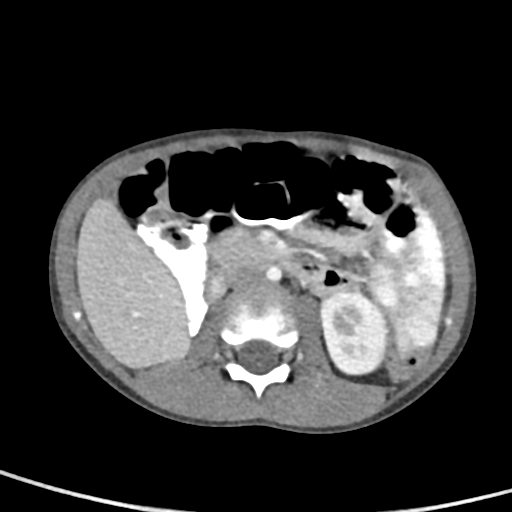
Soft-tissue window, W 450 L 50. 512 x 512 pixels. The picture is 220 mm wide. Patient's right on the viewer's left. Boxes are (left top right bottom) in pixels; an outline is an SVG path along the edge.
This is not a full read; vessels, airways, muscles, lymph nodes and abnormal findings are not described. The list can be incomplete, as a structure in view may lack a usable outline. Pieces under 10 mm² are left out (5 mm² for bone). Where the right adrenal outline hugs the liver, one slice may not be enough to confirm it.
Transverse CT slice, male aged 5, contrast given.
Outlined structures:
Liver at outline M100 197L111 203L135 236L172 276L181 297L188 338V349L183 357L149 367L132 368L116 359L96 335L80 296L77 250L84 219Z. The gallbladder is at (106 183 116 202). Large intestine: outline M280 139L293 141L300 150L298 160L286 176L280 181L252 184L236 197L228 212L208 216V268L204 284L208 312L192 338L188 333L184 301L176 278L120 211V182L136 166L163 154Z; (385 350 429 382). Duodenum: outline M235 228H243L247 233L246 235L235 240L227 248L225 254L231 267V278L229 285L219 301L210 303L206 296L207 281L210 271L209 241Z; (277 258 322 281). Small intestine at outline M306 153L352 154L388 164L405 178L430 213L439 235L445 266L444 301L432 347H414L404 358L400 356L390 321L368 290L367 270L361 262L289 239L267 226L239 224L214 237L212 235L211 215L228 214L237 198L255 184L284 181Z; outline M328 265L334 266L348 277L350 282L346 287L342 289L329 291L323 295H319L316 292L315 286L321 281L324 274V268Z. Pancreas: (228 238 273 265). Spinal canal at (238 342 277 372). The left kidney is at outline M341 291L355 292L367 298L378 309L385 322L387 344L383 357L375 368L365 373L349 374L342 371L334 363L328 350L322 325V304L328 296Z. The bones are at (74 312 79 318); outline M242 305L247 306L246 308L248 312L256 317H261L271 307L279 308L285 323L284 328L279 333L285 334L294 330L297 333L296 341L289 347H280L262 338H251L236 345L229 344L222 337V332L225 328L233 332L235 331L236 325L232 322L234 317L242 311L240 307Z; outline M230 363L237 364L254 375L267 374L282 364H286L289 368V371L287 373L286 378L282 382L269 383L264 387L260 395L258 396L253 386L249 382L242 379H233L231 377L226 368V366Z. Skin surface: outline M206 129H240L271 136L310 131L344 134L414 154L438 173L465 222L475 259L477 289L467 340L452 365L426 392L376 423L345 432L320 434L264 426H201L170 419L142 407L108 384L82 359L61 330L50 298L49 250L62 206L77 184L108 157L151 140Z.